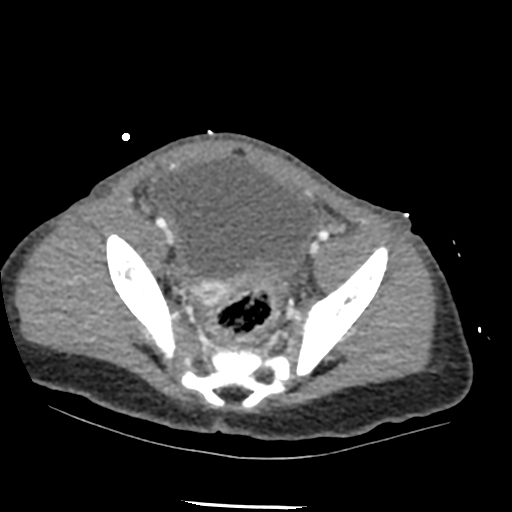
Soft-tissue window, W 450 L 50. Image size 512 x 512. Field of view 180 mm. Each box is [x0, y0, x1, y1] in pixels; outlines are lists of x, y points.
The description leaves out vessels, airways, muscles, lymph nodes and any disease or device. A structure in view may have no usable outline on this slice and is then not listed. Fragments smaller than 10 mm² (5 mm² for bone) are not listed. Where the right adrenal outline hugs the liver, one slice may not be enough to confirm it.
Pediatric CT, axial slice, female under 2 years old, IV contrast given.
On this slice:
[{"structure": "bladder", "location": ["outline 222,155 237,155 253,162 316,208 319,214 317,226 303,245 301,260 294,269 283,272 273,263 255,260 234,277 216,279 194,272 186,263 174,221 153,198 152,187 166,174"], "area": "area 17.5 cm²"},
{"structure": "uterus with cervix", "location": ["[192, 281, 232, 306]"]},
{"structure": "rectum", "location": ["outline 261,282 274,284 278,294 279,318 270,333 255,343 237,344 223,339 206,327 206,318 212,310 236,294"], "area": "area 4.0 cm²"},
{"structure": "bone", "location": ["outline 114,235 126,242 141,258 163,296 172,316 174,348 170,355 160,348 114,286 106,256 107,241", "outline 223,350 247,351 264,362 277,357 284,358 289,364 289,375 283,382 282,389 265,396 254,405 246,406 244,402 251,391 242,385 230,383 217,387 214,392 221,402 214,404 200,392 183,383 182,379 187,373 199,377 210,375 215,369 214,356 with a hole 263,363 274,372 274,380 267,385 256,381 252,374", "outline 381,248 386,251 387,260 373,297 342,337 313,368 305,374 298,373 296,369 303,330 310,310 342,286"]},
{"structure": "body surface (skin)", "location": ["outline 205,132 237,133 272,144 296,156 343,189 397,212 410,223 434,257 451,290 467,339 471,378 459,400 431,415 361,435 277,442 227,435 199,435 135,420 53,389 32,374 1,309 4,303 1,260 32,230 117,170 169,142"]}]